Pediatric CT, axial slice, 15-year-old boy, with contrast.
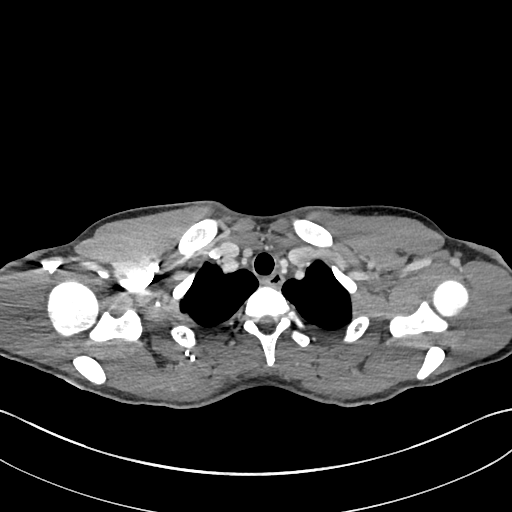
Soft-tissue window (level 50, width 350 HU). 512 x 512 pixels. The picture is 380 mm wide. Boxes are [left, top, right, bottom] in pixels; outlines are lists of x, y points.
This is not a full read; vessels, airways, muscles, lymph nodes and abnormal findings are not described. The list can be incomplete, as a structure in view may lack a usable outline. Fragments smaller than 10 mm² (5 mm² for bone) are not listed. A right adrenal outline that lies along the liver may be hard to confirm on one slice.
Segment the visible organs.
Spinal canal: [257, 315, 274, 330]. The right lung is at outline 207,262 216,266 224,275 246,270 257,281 257,286 237,309 226,319 214,325 199,323 180,306 196,275. Left lung at outline 317,260 321,261 331,271 333,277 349,296 351,317 340,327 327,329 311,323 301,315 296,306 284,295 285,282 292,279 303,279 307,268. Esophagus at [261, 271, 283, 285]. The skeleton is at [48, 282, 97, 335]; [73, 356, 105, 383]; [90, 309, 142, 341]; [171, 326, 194, 347]; outline 191,274 193,274 191,284 182,296 175,299 173,296 173,291 175,287; [179, 219, 216, 257]; outline 283,317 286,317 289,320 289,324 275,340 274,361 271,365 269,365 266,360 266,355 260,339 256,335 246,330 244,328 244,324 247,320 251,320 263,335 268,336 276,330 277,325; [246, 287, 288, 318]; [293, 332, 309, 346]; [294, 220, 332, 246]; outline 332,266 335,266 344,275 353,281 356,285 356,289 354,292 350,292 336,278 332,270; [345, 316, 368, 341]; outline 423,302 425,302 429,308 446,323 447,326 445,329 441,331 427,330 415,334 394,336 390,331 391,321 396,316 405,317 411,315 418,309; outline 434,346 440,348 443,351 444,358 434,370 421,379 417,376 417,374 423,365 426,354 429,349; [434, 281, 467, 315]. The outer skin contour is at outline 202,200 257,216 279,214 304,206 405,208 425,216 454,238 490,248 511,268 511,354 440,383 413,387 391,398 365,405 324,403 286,389 263,385 189,408 117,401 0,355 1,266 37,250 65,244 97,221 118,212.